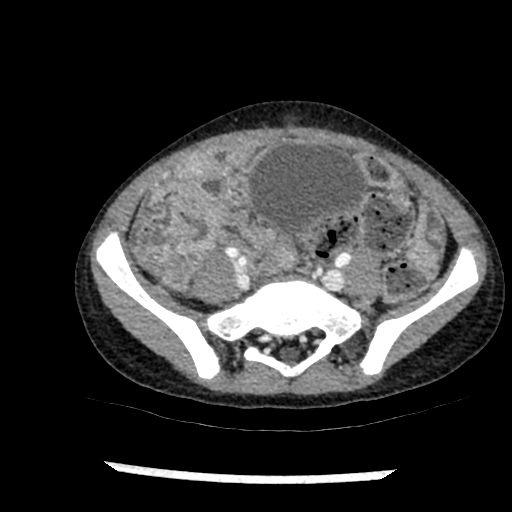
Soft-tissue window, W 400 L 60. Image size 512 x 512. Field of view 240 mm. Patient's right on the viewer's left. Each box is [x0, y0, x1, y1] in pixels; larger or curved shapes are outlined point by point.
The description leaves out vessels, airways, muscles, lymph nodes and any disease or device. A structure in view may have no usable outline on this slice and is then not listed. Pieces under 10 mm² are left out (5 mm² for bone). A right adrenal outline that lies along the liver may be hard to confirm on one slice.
Axial CT, 6 y, male, IV contrast given.
Structures:
- Small intestine: outline 246,135 281,138 260,149 247,163 241,177 247,206 276,232 271,249 252,279 246,255 237,247 217,243 204,256 187,291 178,293 146,272 130,251 128,239 141,200 154,178 179,157 218,140; outline 419,196 426,198 435,206 442,218 445,229 443,259 439,271 433,279 425,270 414,263 409,255 414,238 418,214 417,198
- Large intestine: outline 279,233 294,243 299,253 300,265 297,269 289,273 272,277 263,277 260,275 260,270 271,253; outline 360,151 373,152 388,161 411,190 415,221 407,256 427,275 429,286 425,291 393,304 385,304 381,300 381,267 370,254 351,247 339,251 327,263 319,263 299,245 300,239 322,219 359,213 365,208 370,185 354,155
- Urinary bladder: outline 294,139 327,142 345,150 354,158 368,187 361,210 322,217 297,240 290,239 257,215 250,207 243,187 246,167 260,151 277,142
- Bones: outline 111,233 117,234 131,272 143,290 162,307 195,322 217,358 219,370 211,378 199,376 190,353 178,335 165,322 125,292 99,263 96,251; outline 297,280 322,289 355,310 361,320 359,328 301,372 287,376 260,361 246,359 244,354 252,347 292,368 311,356 326,337 326,333 317,326 290,335 254,327 233,340 221,337 208,327 210,316 243,303 265,285; outline 462,248 469,250 473,256 478,275 477,281 409,324 392,344 381,369 377,373 366,374 360,364 369,349 377,327 386,320 401,317 428,302 446,282
- Skin surface: outline 276,100 329,104 370,122 443,175 484,222 503,269 506,287 503,310 487,343 449,375 398,395 338,407 233,409 179,399 134,383 111,367 92,344 76,302 75,270 84,238 105,202 142,164 193,129 237,108